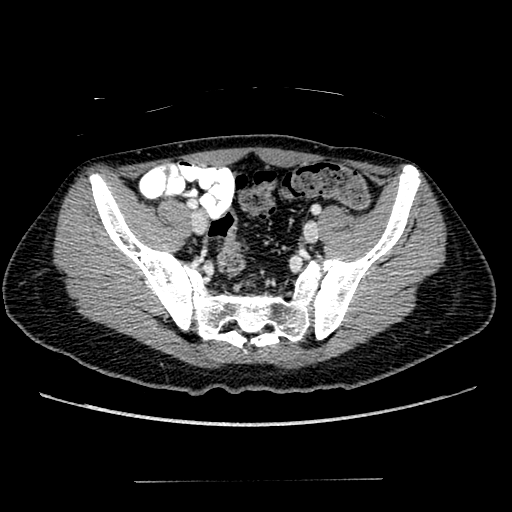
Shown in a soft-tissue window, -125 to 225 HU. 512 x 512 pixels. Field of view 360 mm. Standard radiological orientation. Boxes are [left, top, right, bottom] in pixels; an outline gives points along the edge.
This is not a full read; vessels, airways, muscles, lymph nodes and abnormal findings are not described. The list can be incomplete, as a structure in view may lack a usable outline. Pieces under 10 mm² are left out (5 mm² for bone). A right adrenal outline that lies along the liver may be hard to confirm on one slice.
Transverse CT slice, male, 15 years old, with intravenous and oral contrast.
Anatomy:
- Small intestine: outline 178,160 186,161 200,168 225,166 232,172 233,194 228,206 219,215 210,216 194,196 160,195 150,198 141,191 139,182 147,171 156,165; 16.7 cm²
- Large intestine: outline 229,208 231,208 235,213 238,220 238,232 240,238 247,247 245,253 246,267 245,270 238,276 226,273 218,265 217,255 222,247 223,241 220,238 211,239 206,236 210,220 220,217; outline 321,160 337,162 359,173 368,187 370,204 359,211 324,197 290,200 277,191 275,211 267,219 255,221 240,208 235,185 237,172 245,171 250,174 259,168 271,168 280,174; 33.6 cm²
- Bones: outline 406,166 416,169 419,184 403,231 360,278 339,324 319,339 314,326 314,301 311,300 306,306 310,324 306,332 293,341 280,335 277,342 265,345 256,345 251,340 274,333 276,327 271,322 257,330 247,331 234,318 229,319 217,330 219,333 238,333 245,339 240,346 224,340 205,339 199,332 195,310 188,327 180,327 154,293 139,266 110,237 94,201 90,181 94,174 104,181 126,225 142,244 152,250 167,252 182,266 195,270 202,278 208,297 267,297 289,302 296,290 296,281 310,262 320,268 327,260 354,262 375,246 388,224 with a hole 320,269 323,269 326,275 316,294 315,289
- Skin surface: outline 235,134 282,134 332,146 365,148 404,158 423,169 462,219 491,270 496,301 485,327 398,375 358,389 325,388 308,393 233,393 213,389 201,395 188,395 143,387 93,371 37,344 12,320 1,296 1,276 27,229 76,167 106,154